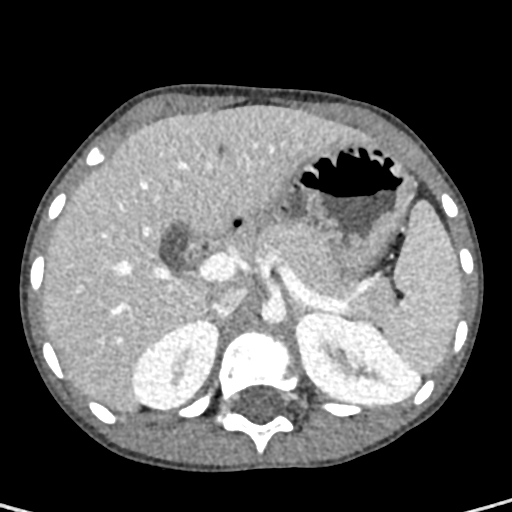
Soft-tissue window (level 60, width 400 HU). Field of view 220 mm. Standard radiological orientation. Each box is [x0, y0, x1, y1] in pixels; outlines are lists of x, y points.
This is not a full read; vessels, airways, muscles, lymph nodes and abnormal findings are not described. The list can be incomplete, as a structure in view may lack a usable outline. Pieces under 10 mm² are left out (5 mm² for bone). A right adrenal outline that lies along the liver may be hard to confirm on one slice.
Axial CT image, 6-year-old male, with contrast.
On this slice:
The liver is at outline 246,106 275,106 305,112 353,128 375,143 342,144 319,151 302,163 274,193 248,209 235,209 208,233 198,233 181,215 172,216 162,223 155,241 155,255 163,268 176,277 192,276 218,286 210,296 208,310 203,317 170,329 137,360 131,375 131,390 137,408 123,410 112,407 77,385 48,336 44,317 44,274 54,230 75,192 141,128 168,116 205,114. Right kidney at outline 196,321 213,324 218,331 213,361 204,381 191,397 174,407 157,408 142,403 133,390 133,376 139,360 162,336 179,326. Gallbladder at [157, 217, 194, 275]. Right adrenal gland: [206, 316, 222, 326]. Duodenum: outline 236,211 242,211 246,213 252,220 253,225 243,231 227,237 218,243 212,243 209,240 209,237 222,227 228,221 232,214. Spinal canal at [236, 386, 282, 420]. Stomach at outline 343,146 370,146 384,151 405,169 412,182 409,203 394,239 373,265 356,272 349,272 340,265 330,234 318,217 260,224 252,216 252,210 276,194 304,164 323,152. Pancreas at outline 279,223 304,223 314,228 328,244 337,266 347,274 359,275 356,295 361,294 373,281 386,278 397,300 396,309 378,325 364,319 351,318 343,301 309,289 291,272 278,252 265,252 258,245 261,232. Left adrenal gland: [292, 305, 305, 320]. Left kidney: outline 311,312 373,325 396,354 419,375 418,387 406,398 383,405 349,403 323,392 306,372 296,338 298,321. The spleen is at outline 421,200 429,202 435,210 453,247 460,274 459,307 447,349 438,364 424,373 409,365 383,332 384,322 406,300 394,282 393,272 407,234 412,208. The bones are at [30, 256, 44, 289]; [43, 343, 62, 377]; [49, 194, 65, 218]; [86, 148, 103, 165]; [89, 402, 115, 423]; [179, 395, 209, 417]; outline 227,413 239,414 250,422 258,425 264,425 278,416 282,416 290,422 292,428 289,431 276,431 273,433 262,451 260,452 258,451 253,439 247,433 241,430 228,430 224,427 221,421 218,421 219,416 223,418; outline 248,332 270,336 285,347 289,362 282,377 284,380 295,377 297,380 293,388 286,391 268,384 252,384 235,392 227,399 224,398 219,379 224,353 231,342; [324, 403, 360, 416]; [414, 380, 433, 404]; [442, 194, 457, 216]; [454, 321, 467, 351]; [460, 249, 473, 273]. The skin surface is at outline 188,83 316,90 377,106 401,120 422,140 461,194 475,229 482,261 483,297 477,334 467,363 444,402 424,421 388,445 324,469 261,469 221,475 167,471 124,459 98,443 68,416 44,383 28,347 19,303 22,255 36,209 70,156 119,106 148,90.